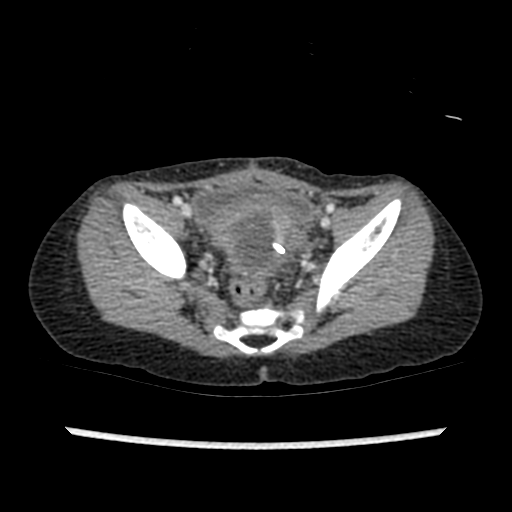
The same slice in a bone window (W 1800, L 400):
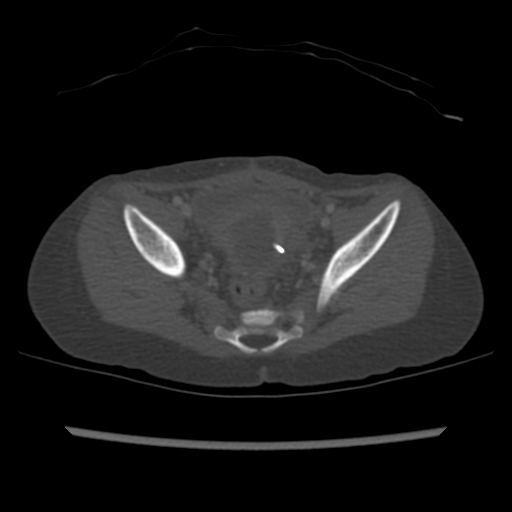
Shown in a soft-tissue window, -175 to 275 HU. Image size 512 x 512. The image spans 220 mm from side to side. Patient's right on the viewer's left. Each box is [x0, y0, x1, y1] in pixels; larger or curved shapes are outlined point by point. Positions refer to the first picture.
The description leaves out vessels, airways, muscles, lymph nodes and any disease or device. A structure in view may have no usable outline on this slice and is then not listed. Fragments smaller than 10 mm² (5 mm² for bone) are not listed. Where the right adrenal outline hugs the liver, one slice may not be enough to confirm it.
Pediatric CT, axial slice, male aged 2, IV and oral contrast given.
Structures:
Urinary bladder: outline 245,186 299,196 308,203 310,207 309,213 306,218 297,220 273,205 260,202 245,202 209,221 201,222 196,219 192,205 192,201 196,196 210,192 234,190. Rectum: [228, 278, 266, 308]. The prostate is at outline 248,205 266,206 277,210 284,215 289,227 275,267 267,276 257,279 238,274 224,250 215,245 209,236 210,231 217,224. Bones at outline 126,204 136,206 173,238 181,250 185,261 185,270 181,277 173,278 160,273 141,256 126,229 123,218 123,209; outline 264,308 281,314 275,319 284,332 289,332 297,323 293,314 296,311 301,310 303,313 303,320 298,324 303,330 301,336 290,339 269,352 263,352 261,350 262,348 271,345 278,338 275,335 266,333 246,333 240,336 239,340 244,345 257,350 252,353 246,353 229,342 215,336 214,329 216,326 220,326 224,330 230,332 240,326 242,322 241,314 243,312; outline 395,199 400,202 399,213 383,245 338,290 336,296 332,296 318,311 317,298 320,280 334,252. Skin surface: outline 240,156 290,158 342,174 389,174 420,189 457,233 477,272 482,296 481,312 467,341 439,360 370,377 321,385 267,384 244,388 217,388 171,381 134,369 87,361 61,348 38,320 29,297 29,275 34,256 56,219 85,190 104,178 195,160.